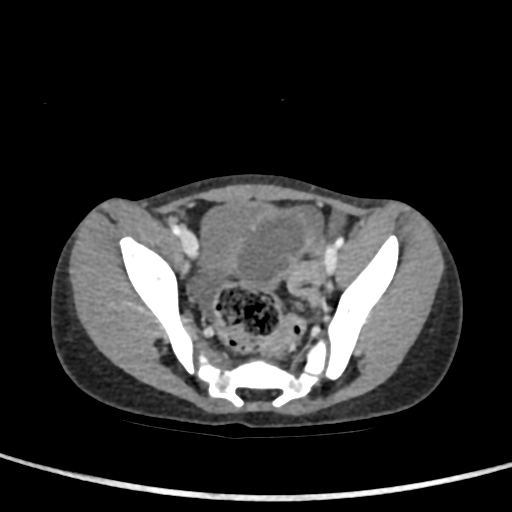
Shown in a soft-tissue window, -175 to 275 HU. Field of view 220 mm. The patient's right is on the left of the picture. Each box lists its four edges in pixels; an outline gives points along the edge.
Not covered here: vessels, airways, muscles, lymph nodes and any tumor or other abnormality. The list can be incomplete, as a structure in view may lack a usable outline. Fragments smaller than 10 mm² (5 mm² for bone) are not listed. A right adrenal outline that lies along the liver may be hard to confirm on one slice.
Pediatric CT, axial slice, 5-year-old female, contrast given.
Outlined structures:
The urinary bladder is at outline (228, 202) (257, 202) (271, 204) (273, 207) (250, 227) (222, 265) (209, 268) (202, 267) (198, 262) (202, 245) (202, 215) (209, 208). Large intestine at outline (235, 282) (254, 283) (267, 288) (280, 300) (284, 314) (293, 311) (307, 319) (301, 342) (290, 357) (273, 360) (252, 353) (233, 353) (221, 342) (212, 320) (212, 298) (220, 286); left=286, top=258, right=325, bottom=309. Small intestine at outline (298, 204) (310, 204) (320, 210) (324, 234) (332, 208) (347, 213) (344, 228) (327, 244) (323, 255) (318, 257) (305, 253) (274, 289) (254, 281) (229, 279) (222, 267) (252, 227) (274, 208). Skeleton: outline (125, 237) (130, 237) (157, 254) (175, 276) (178, 313) (192, 344) (192, 373) (178, 359) (165, 329) (136, 291) (128, 276) (120, 245) (120, 240); outline (321, 341) (325, 345) (325, 358) (323, 368) (316, 376) (317, 380) (304, 395) (290, 399) (280, 406) (272, 403) (283, 393) (281, 388) (239, 386) (234, 391) (243, 403) (236, 406) (226, 398) (212, 396) (209, 392) (210, 384) (198, 375) (202, 365) (200, 357) (203, 356) (208, 364) (219, 370) (220, 379) (226, 371) (251, 362) (262, 361) (275, 366) (297, 380) (307, 372) (305, 367) (308, 362) (308, 354); outline (392, 235) (398, 243) (393, 276) (361, 326) (343, 371) (332, 379) (326, 375) (331, 347) (328, 328) (340, 298). Outer skin contour: outline (236, 174) (284, 176) (345, 194) (394, 200) (415, 209) (435, 227) (457, 269) (462, 294) (462, 323) (452, 361) (427, 396) (396, 413) (359, 422) (294, 429) (252, 429) (192, 425) (127, 413) (94, 399) (69, 377) (54, 347) (50, 302) (58, 259) (78, 224) (95, 207) (108, 200) (150, 196) (199, 180).